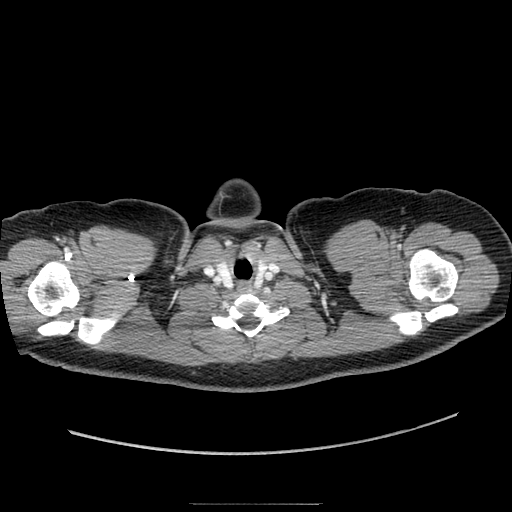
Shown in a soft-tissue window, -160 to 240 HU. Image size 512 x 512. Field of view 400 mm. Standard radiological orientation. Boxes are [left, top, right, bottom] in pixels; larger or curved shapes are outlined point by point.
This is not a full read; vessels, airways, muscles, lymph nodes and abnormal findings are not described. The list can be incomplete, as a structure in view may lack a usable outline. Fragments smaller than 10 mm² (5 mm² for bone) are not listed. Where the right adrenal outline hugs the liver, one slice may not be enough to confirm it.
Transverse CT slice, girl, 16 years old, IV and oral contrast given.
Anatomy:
| Organ or tissue | Where |
|---|---|
| Esophagus | [236, 284, 252, 292] |
| Spinal canal | [239, 316, 258, 329] |
| Bones | [27, 262, 79, 315]; [38, 320, 73, 335]; [78, 317, 113, 343]; outline 231,306 234,306 241,314 240,317 235,318 233,320 239,327 238,330 233,326 229,328 221,328 217,326 212,320 214,316 229,316 229,309; outline 248,293 255,296 261,302 268,306 267,309 270,313 273,313 283,308 286,308 288,310 288,313 271,324 265,324 258,332 252,336 248,336 245,332 255,329 262,321 259,316 254,314 256,308 259,305 256,302 243,301 236,305 235,301 242,294; [392, 311, 421, 334]; [409, 250, 457, 301]; outline 446,304 451,304 455,306 457,308 457,311 453,314 445,315 433,321 429,321 426,318 426,312 429,312 438,306 |
| Skin surface | outline 233,175 241,176 255,189 262,214 272,222 281,221 304,200 341,196 363,188 399,188 420,192 446,190 479,204 495,218 511,240 510,292 503,314 489,327 449,349 410,365 346,375 288,389 247,393 209,391 80,373 43,363 20,350 1,294 1,225 7,218 25,210 61,202 109,202 134,198 167,206 189,223 198,224 216,190 |